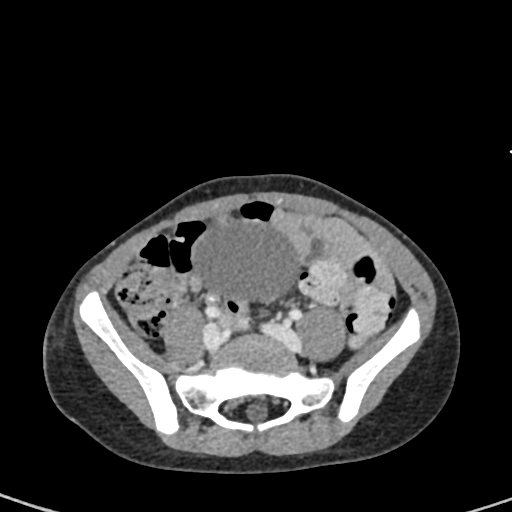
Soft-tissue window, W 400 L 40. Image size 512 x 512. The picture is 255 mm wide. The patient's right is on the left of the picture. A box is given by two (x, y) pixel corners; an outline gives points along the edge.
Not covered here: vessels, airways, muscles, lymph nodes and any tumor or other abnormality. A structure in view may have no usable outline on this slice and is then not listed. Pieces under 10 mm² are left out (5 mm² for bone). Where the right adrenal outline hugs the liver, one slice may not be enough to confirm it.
CT, axial slice, 5 y, male, with contrast.
On this slice:
| Label | Position |
|---|---|
| Small intestine | outline (254, 200) (291, 212) (333, 216) (350, 224) (380, 255) (391, 272) (396, 292) (381, 287) (376, 258) (364, 251) (350, 266) (355, 280) (355, 297) (340, 311) (340, 290) (348, 281) (340, 260) (313, 258) (307, 268) (300, 269) (292, 244) (279, 229) (264, 221) (229, 219) (209, 228) (199, 238) (191, 254) (192, 265) (208, 288) (203, 301) (199, 305) (178, 305) (179, 277) (170, 253) (174, 226) (181, 221) (208, 218) |
| Large intestine | outline (158, 233) (165, 234) (168, 239) (171, 267) (177, 276) (177, 292) (172, 309) (163, 320) (161, 336) (147, 339) (133, 329) (125, 310) (116, 298) (115, 285) (121, 273) (142, 247); outline (224, 297) (241, 298) (246, 299) (248, 301) (253, 317) (253, 325) (250, 328) (245, 331) (236, 332) (225, 329) (220, 325) (219, 304); outline (315, 260) (336, 261) (340, 262) (343, 267) (346, 275) (346, 281) (338, 290) (339, 301) (335, 307) (309, 299) (298, 286) (298, 276) (301, 272) (307, 270) (310, 264); outline (364, 254) (370, 254) (373, 257) (379, 287) (393, 294) (396, 302) (388, 324) (366, 345) (354, 350) (348, 346) (346, 341) (344, 311) (357, 297) (357, 280) (352, 271) (352, 266) |
| Urinary bladder | outline (238, 220) (271, 226) (287, 240) (293, 251) (293, 277) (287, 287) (274, 297) (252, 298) (216, 291) (203, 280) (194, 264) (193, 255) (203, 236) (220, 224) |
| Skeleton | outline (92, 292) (97, 293) (108, 319) (129, 352) (142, 363) (157, 371) (164, 379) (176, 410) (178, 427) (174, 432) (164, 433) (156, 427) (151, 406) (138, 379) (82, 319) (80, 306) (86, 296); outline (231, 367) (279, 378) (295, 372) (309, 380) (326, 378) (332, 382) (333, 389) (329, 399) (321, 407) (299, 413) (285, 423) (261, 430) (258, 428) (260, 424) (279, 418) (288, 411) (291, 402) (287, 398) (269, 393) (250, 393) (225, 399) (217, 406) (218, 413) (231, 422) (252, 426) (251, 430) (226, 428) (207, 416) (191, 411) (178, 393) (176, 381) (181, 376) (214, 376) (218, 370); outline (412, 309) (417, 314) (419, 337) (393, 357) (374, 376) (363, 394) (357, 413) (348, 421) (343, 421) (339, 417) (339, 413) (346, 393) (348, 378) (392, 338) |
| Outer skin contour | outline (259, 174) (293, 174) (326, 184) (387, 219) (428, 256) (447, 285) (457, 315) (459, 358) (451, 391) (437, 415) (416, 436) (391, 451) (364, 460) (256, 474) (170, 471) (128, 461) (96, 442) (54, 403) (43, 369) (44, 336) (52, 312) (72, 277) (92, 256) (167, 202) (209, 180) |